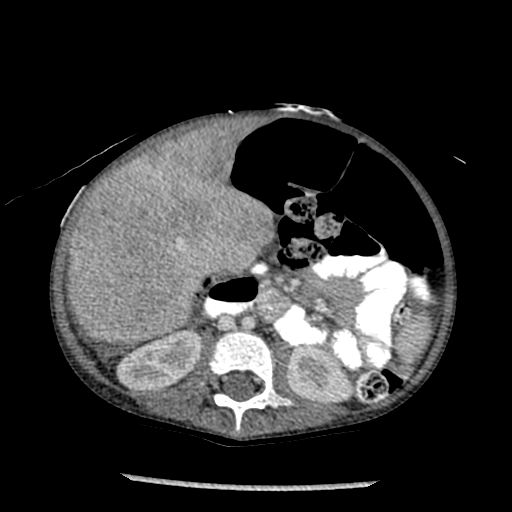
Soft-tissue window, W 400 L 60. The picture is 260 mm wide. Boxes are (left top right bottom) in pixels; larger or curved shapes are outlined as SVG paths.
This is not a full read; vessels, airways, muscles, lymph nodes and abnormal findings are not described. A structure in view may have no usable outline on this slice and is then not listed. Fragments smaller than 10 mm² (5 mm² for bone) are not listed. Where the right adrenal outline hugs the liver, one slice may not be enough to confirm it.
Axial CT, boy aged 3, IV and oral contrast given.
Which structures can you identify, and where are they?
[{"structure": "liver", "location": ["outline M252 117H274L275 120L250 131L237 142L229 183L269 209L274 226L270 241L243 272L231 276L208 274L195 294L188 319L180 327L139 341H112L88 335L78 323L70 304L66 264L76 218L95 187L123 162L168 140L206 124Z"], "area": "area 78.4 cm²"},
{"structure": "right kidney", "location": ["outline M181 331L198 334L201 342L199 358L187 374L168 386L154 389L136 390L121 383L117 376V368L126 355L149 342Z"], "area": "area 9.1 cm²"},
{"structure": "large bowel", "location": ["(196 278 212 303)", "outline M282 118L313 120L341 130L380 151L400 169L425 202L437 229L444 257V281L440 288L430 290L419 273L392 261L381 241L373 256L332 253L295 270L275 267L261 260L260 254L275 240L276 213L267 203L236 185L231 177L241 141Z", "(355 367 405 403)", "(392 300 414 325)"], "area": "area 62.1 cm²"},
{"structure": "duodenum", "location": ["outline M246 276H253L257 280L268 284L287 300L283 309L273 319L265 321L257 314L251 313L213 317L205 313L204 300L213 284Z"], "area": "area 6.9 cm²"},
{"structure": "small bowel", "location": ["outline M381 251L389 261L401 265L411 277L423 280L434 296L430 305L407 314L393 331L390 358L386 363L349 375L325 347L310 343L292 346L281 339L273 326L285 317L289 298L278 285L253 268L255 264L262 262L284 272L297 273L311 268L326 256L371 257Z"], "area": "area 32.5 cm²"},
{"structure": "left kidney", "location": ["outline M300 345L318 347L337 360L353 390L347 399L335 402L313 401L298 396L292 390L287 380L288 363L293 350Z"], "area": "area 7.4 cm²"},
{"structure": "spleen", "location": ["(395 312 431 361)"], "area": "area 3.3 cm²"},
{"structure": "bone", "location": ["outline M237 332L255 336L264 343L270 353L272 387L280 397L291 401L290 405L278 404L273 406L267 403L262 408L249 407L245 409L241 414L238 429L234 410L229 406L218 405L214 397L217 394H222L234 401L244 402L262 393L266 387L265 381L249 368H235L223 373H217L212 369L210 363L216 360L214 357L216 345L226 335Z"]},
{"structure": "body surface (skin)", "location": ["outline M286 106H322L345 112L346 115L339 116L398 156L435 202L446 225L456 262L453 324L437 365L413 394L380 417L346 427L286 437L231 440L145 419L109 404L90 390L73 371L58 343L52 323L50 267L68 206L77 192L107 163L168 126L205 114Z"]}]